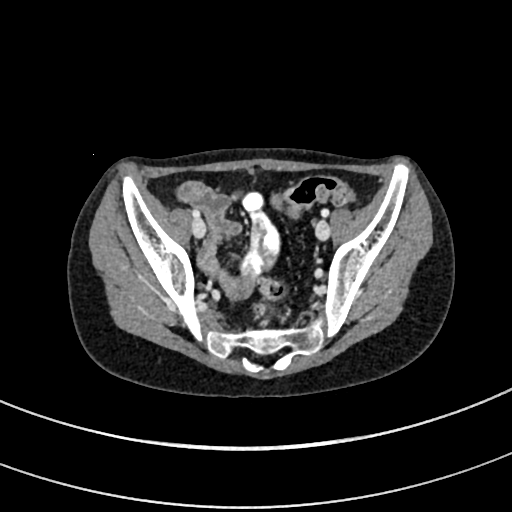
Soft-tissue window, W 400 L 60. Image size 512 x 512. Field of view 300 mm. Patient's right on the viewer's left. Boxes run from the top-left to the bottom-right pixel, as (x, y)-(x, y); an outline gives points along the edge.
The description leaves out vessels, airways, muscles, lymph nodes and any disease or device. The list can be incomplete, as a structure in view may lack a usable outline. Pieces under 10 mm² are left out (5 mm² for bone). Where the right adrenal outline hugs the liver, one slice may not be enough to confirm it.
Axial CT image, 10-year-old girl, contrast given.
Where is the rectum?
Outline (258, 303) (272, 304) (275, 308) (274, 316) (272, 318) (266, 318) (255, 315) (253, 312) (253, 307); 1.1 cm².
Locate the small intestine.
Outline (186, 180) (198, 180) (217, 193) (229, 195) (240, 188) (263, 196) (262, 209) (279, 233) (280, 246) (273, 267) (255, 279) (253, 291) (247, 299) (229, 299) (219, 283) (198, 267) (196, 256) (209, 228) (198, 208) (176, 198) (177, 188); 25.5 cm².
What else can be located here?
- Large intestine: outline (261, 276) (266, 276) (281, 281) (287, 290) (286, 295) (277, 300) (271, 300) (263, 295) (256, 284) (257, 279); outline (315, 175) (327, 175) (339, 178) (355, 192) (355, 200) (337, 207) (331, 203) (330, 198) (325, 203) (315, 201) (311, 208) (304, 210) (298, 219) (282, 213) (270, 204) (269, 198) (273, 194) (281, 193) (287, 188) (291, 188) (304, 177); 9.6 cm²
- Bones: outline (126, 177) (131, 178) (158, 225) (187, 254) (193, 274) (193, 300) (200, 326) (200, 340) (193, 334) (179, 308) (163, 288) (134, 235) (123, 197) (123, 183); outline (319, 321) (321, 322) (319, 327) (322, 332) (319, 348) (307, 355) (294, 354) (288, 365) (283, 369) (276, 369) (274, 365) (278, 360) (292, 352) (293, 349) (288, 344) (271, 353) (258, 352) (246, 345) (232, 345) (224, 357) (216, 355) (208, 347) (207, 338) (209, 332) (215, 332) (219, 335) (237, 335) (261, 330) (301, 330); (242, 358)-(261, 372); outline (399, 164) (405, 166) (408, 173) (395, 223) (359, 285) (344, 321) (338, 330) (329, 336) (325, 306) (329, 271) (334, 255) (342, 244) (359, 235) (372, 221) (386, 195) (394, 168)
- Skin surface: outline (222, 148) (303, 148) (360, 159) (404, 156) (417, 164) (445, 211) (455, 252) (455, 280) (447, 314) (435, 338) (418, 357) (386, 377) (354, 387) (297, 397) (230, 399) (181, 395) (135, 385) (111, 375) (88, 355) (74, 327) (66, 281) (72, 231) (86, 199) (102, 175) (124, 158) (165, 159)